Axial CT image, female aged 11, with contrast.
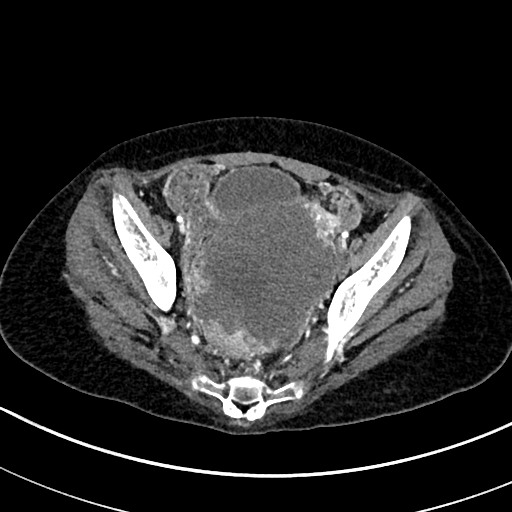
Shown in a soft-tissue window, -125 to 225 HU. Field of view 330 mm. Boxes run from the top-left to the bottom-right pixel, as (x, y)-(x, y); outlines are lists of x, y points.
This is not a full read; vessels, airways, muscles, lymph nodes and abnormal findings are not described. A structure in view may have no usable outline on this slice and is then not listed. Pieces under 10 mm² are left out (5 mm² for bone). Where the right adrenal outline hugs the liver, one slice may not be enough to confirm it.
Outlined structures:
Uterus and cervix at outline (308, 199) (319, 200) (328, 211) (340, 217) (341, 224) (334, 232) (338, 247) (335, 280) (294, 343) (280, 351) (244, 355) (227, 338) (202, 325) (196, 318) (191, 303) (192, 256) (212, 229) (228, 218) (258, 208). Rectum: outline (207, 329) (215, 332) (227, 340) (231, 346) (240, 354) (240, 356) (238, 358) (233, 358) (220, 349) (211, 345) (206, 340) (204, 334) (204, 331). Urinary bladder: outline (249, 166) (270, 167) (287, 174) (297, 183) (299, 195) (290, 201) (264, 205) (231, 216) (218, 215) (211, 202) (211, 196) (217, 183) (227, 172). The gonad (ovary) is at (338, 260)-(349, 280). Bones at outline (121, 195) (128, 201) (148, 232) (173, 260) (175, 296) (166, 310) (160, 308) (153, 301) (141, 276) (121, 244) (115, 227) (112, 207) (114, 198) (118, 199); outline (203, 376) (215, 384) (223, 380) (229, 381) (233, 378) (249, 377) (260, 381) (274, 391) (288, 384) (297, 383) (300, 386) (301, 394) (299, 397) (271, 403) (265, 408) (260, 417) (253, 420) (249, 420) (244, 415) (236, 418) (224, 412) (223, 403) (218, 397) (205, 391) (197, 391) (194, 388) (193, 382) with a hole (234, 401) (243, 404) (255, 401) (257, 403) (243, 414) (233, 403); outline (404, 216) (409, 218) (410, 231) (399, 265) (371, 297) (358, 320) (335, 345) (331, 357) (327, 360) (329, 335) (327, 314) (336, 290) (346, 278) (372, 257). Skin surface: outline (235, 116) (290, 118) (337, 128) (389, 150) (425, 174) (510, 270) (510, 358) (481, 384) (406, 413) (305, 431) (226, 435) (81, 393) (40, 373) (17, 357) (0, 336) (1, 265) (43, 207) (93, 160) (121, 142) (171, 126).